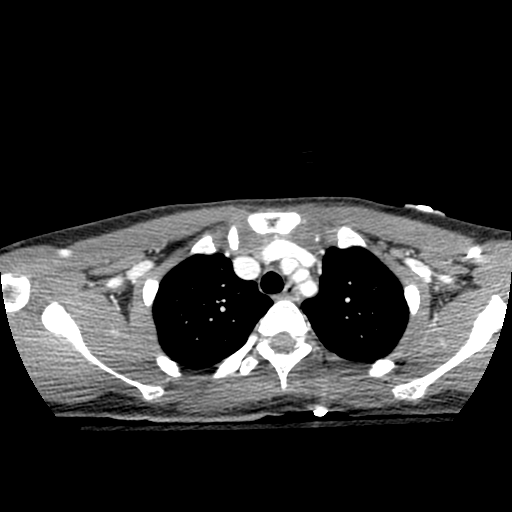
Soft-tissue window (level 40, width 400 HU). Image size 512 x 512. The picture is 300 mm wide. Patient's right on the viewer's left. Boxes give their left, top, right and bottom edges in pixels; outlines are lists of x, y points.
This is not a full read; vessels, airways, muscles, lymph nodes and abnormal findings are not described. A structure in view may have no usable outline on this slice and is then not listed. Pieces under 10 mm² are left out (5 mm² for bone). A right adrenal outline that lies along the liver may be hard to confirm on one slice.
CT, axial slice, 13-year-old female, contrast-enhanced.
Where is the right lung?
Outline (216, 254) (230, 262) (233, 273) (240, 280) (254, 282) (257, 290) (271, 303) (238, 348) (209, 365) (192, 367) (174, 359) (162, 346) (154, 319) (154, 302) (162, 281) (177, 266) (193, 256) with a hole (222, 297) (226, 299) (224, 312) (215, 302); 30.8 cm².
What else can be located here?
Spinal canal: left=271, top=331, right=294, bottom=352
Left lung: outline (331, 248) (367, 251) (401, 287) (407, 320) (394, 345) (384, 355) (373, 359) (339, 355) (323, 343) (303, 309) (307, 300) (320, 293) (324, 257); 28.5 cm²
Esophagus: left=286, top=285, right=293, bottom=294
Bones: left=2, top=274, right=30, bottom=312; outline (53, 302) (60, 305) (74, 321) (78, 327) (84, 345) (97, 360) (113, 372) (125, 378) (147, 386) (158, 386) (163, 392) (150, 399) (145, 398) (135, 385) (128, 383) (113, 373) (91, 362) (69, 341) (67, 341) (65, 337) (62, 335) (58, 336) (47, 329) (42, 323) (41, 317) (44, 310); left=142, top=279, right=157, bottom=305; left=157, top=356, right=179, bottom=376; left=192, top=236, right=215, bottom=252; outline (251, 336) (255, 336) (256, 339) (241, 360) (243, 361) (248, 357) (252, 357) (257, 362) (255, 365) (244, 375) (241, 374) (240, 368) (238, 367) (231, 373) (228, 373) (224, 376) (214, 377) (219, 367) (224, 361) (244, 346); left=228, top=227, right=238, bottom=248; left=248, top=212, right=300, bottom=234; outline (287, 301) (290, 301) (303, 316) (303, 320) (308, 328) (304, 334) (303, 341) (311, 346) (311, 349) (288, 371) (286, 386) (283, 388) (276, 369) (256, 347) (265, 339) (269, 340) (268, 345) (276, 354) (289, 354) (297, 348) (295, 347) (297, 341) (287, 331) (280, 331) (269, 336) (263, 335) (258, 330) (261, 320) (268, 311) (273, 306); left=337, top=227, right=365, bottom=247; left=370, top=359, right=393, bottom=376; outline (493, 295) (498, 295) (505, 306) (500, 327) (493, 332) (486, 344) (480, 350) (474, 352) (436, 378) (425, 388) (419, 397) (396, 396) (392, 390) (396, 386) (422, 378) (443, 365) (460, 350) (468, 340) (473, 323) (478, 314) (484, 310); left=404, top=284, right=420, bottom=314
Skin surface: outline (295, 196) (364, 198) (402, 206) (420, 215) (450, 216) (510, 234) (511, 282) (501, 329) (481, 377) (458, 411) (431, 410) (393, 415) (371, 410) (342, 415) (334, 407) (323, 405) (310, 411) (293, 411) (266, 419) (205, 421) (178, 418) (150, 422) (128, 417) (116, 420) (61, 417) (50, 408) (27, 371) (10, 323) (1, 312) (4, 309) (0, 283) (1, 248) (39, 234) (158, 204)